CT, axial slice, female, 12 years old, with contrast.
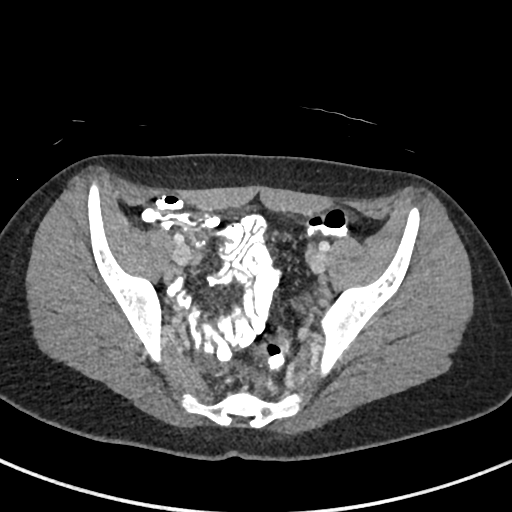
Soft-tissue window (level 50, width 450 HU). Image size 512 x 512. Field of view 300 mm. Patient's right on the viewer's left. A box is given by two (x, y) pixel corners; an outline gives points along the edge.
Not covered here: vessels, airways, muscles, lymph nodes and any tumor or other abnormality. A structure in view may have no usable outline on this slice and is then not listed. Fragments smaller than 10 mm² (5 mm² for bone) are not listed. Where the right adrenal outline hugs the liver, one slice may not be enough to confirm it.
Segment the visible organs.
[{"structure": "large intestine", "location": ["(140, 206)-(160, 224)", "outline (279, 324) (283, 324) (291, 331) (293, 345) (281, 373) (280, 383) (282, 391) (280, 394) (272, 395) (258, 391) (241, 381) (236, 376) (235, 369) (239, 362) (250, 362) (252, 360) (251, 352) (258, 339) (266, 331)", "(288, 288)-(314, 317)", "(304, 204)-(348, 239)"]},
{"structure": "small intestine", "location": ["outline (163, 193) (178, 196) (188, 211) (218, 216) (221, 219) (216, 231) (248, 214) (257, 214) (265, 221) (271, 256) (281, 271) (281, 282) (273, 292) (267, 322) (261, 333) (227, 361) (211, 359) (196, 350) (183, 314) (165, 289) (177, 275) (184, 273) (186, 291) (203, 306) (215, 308) (237, 304) (243, 296) (242, 285) (239, 282) (214, 287) (208, 285) (206, 275) (221, 263) (216, 254) (217, 246) (214, 243) (200, 263) (192, 266) (190, 243) (179, 232) (160, 224) (161, 213) (154, 201)"]},
{"structure": "bones", "location": ["outline (92, 185) (98, 189) (104, 233) (114, 259) (126, 273) (146, 279) (156, 293) (161, 318) (158, 361) (147, 352) (98, 269) (91, 244) (88, 217) (88, 196)", "outline (238, 393) (247, 393) (264, 402) (275, 404) (287, 396) (294, 394) (300, 400) (297, 403) (298, 409) (294, 414) (275, 418) (261, 427) (250, 425) (250, 422) (255, 418) (254, 415) (244, 416) (228, 413) (226, 415) (231, 421) (227, 425) (222, 425) (206, 415) (188, 411) (183, 405) (184, 395) (186, 394) (189, 394) (199, 404) (213, 406) (228, 396)", "outline (413, 208) (418, 211) (419, 224) (410, 260) (400, 284) (364, 324) (330, 369) (323, 374) (321, 363) (326, 339) (322, 327) (324, 316) (345, 290) (366, 286) (378, 279) (386, 270) (397, 251) (409, 213)"]},
{"structure": "skin surface", "location": ["outline (206, 153) (331, 160) (409, 172) (441, 188) (472, 220) (510, 276) (510, 400) (481, 417) (449, 429) (355, 453) (300, 462) (254, 459) (197, 461) (103, 443) (43, 423) (1, 401) (1, 227) (44, 183) (84, 158) (103, 154) (168, 156)"]}]